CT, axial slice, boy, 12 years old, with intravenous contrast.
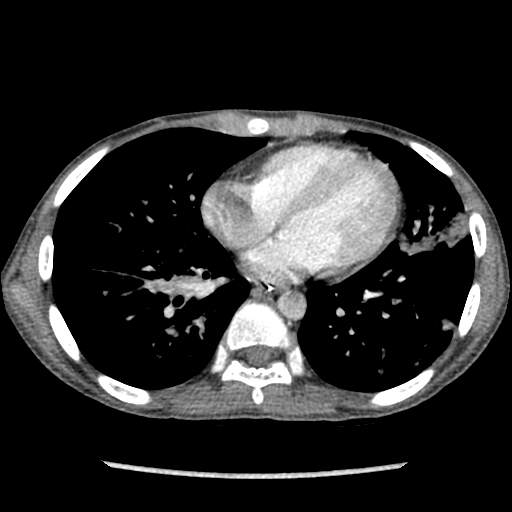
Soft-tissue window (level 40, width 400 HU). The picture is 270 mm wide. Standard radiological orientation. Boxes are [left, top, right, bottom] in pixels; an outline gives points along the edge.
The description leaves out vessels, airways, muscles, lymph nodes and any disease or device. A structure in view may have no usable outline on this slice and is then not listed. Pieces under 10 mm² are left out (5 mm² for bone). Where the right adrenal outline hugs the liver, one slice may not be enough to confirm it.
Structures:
Right lung: outline 173,128 198,128 234,138 260,138 264,141 263,145 226,167 205,188 197,207 203,231 227,253 233,270 228,275 213,276 206,267 190,265 168,277 142,277 115,269 90,269 115,274 127,282 128,278 142,282 119,293 118,297 140,290 146,290 155,298 163,294 167,304 161,313 167,321 188,303 197,304 239,279 249,285 249,291 233,312 211,356 196,373 174,385 145,389 101,371 78,346 54,296 54,227 64,201 105,156 133,140 with a hole 109,221 120,224 122,231 118,234 with a hole 147,263 156,271 141,272 139,269 with a hole 203,311 208,319 206,335 201,343 195,328 190,334 182,333 177,338 163,331 170,323 182,329; [176, 297, 181, 303]
Heart: outline 298,138 332,139 362,148 390,170 400,192 400,215 390,242 361,268 332,283 297,285 246,269 215,238 203,216 204,197 223,172 271,144
Spinal canal: [247, 346, 270, 365]
Esophagus: [256, 278, 279, 294]
Left lung: outline 466,237 471,239 473,248 471,284 459,320 454,322 446,316 438,323 433,322 435,328 448,332 450,337 445,348 426,367 406,381 378,391 339,387 316,372 298,340 298,331 308,309 306,293 311,288 342,283 371,263 393,242 409,257 432,252 440,243 452,249 with a hole 390,267 394,270 392,273 378,282 378,276 with a hole 366,287 386,288 388,291 380,298 361,304 361,292 with a hole 394,295 403,302 393,306 389,299 with a hole 339,305 346,311 342,318 335,314; outline 360,132 394,140 418,154 449,180 461,201 462,208 456,211 440,229 437,229 435,220 438,215 434,214 436,208 432,203 425,202 422,205 427,209 426,229 421,230 422,220 419,217 416,217 410,227 406,228 408,210 402,186 388,161 382,160 368,145 351,136
Skeleton: [38, 236, 53, 279]; outline 52,306 59,312 75,342 78,351 77,359 73,358 63,348 54,333 49,318 49,311; outline 103,149 105,150 105,152 98,161 75,185 64,199 59,204 56,205 54,203 54,199 64,180 81,163; outline 104,376 111,378 122,384 143,390 147,394 148,400 145,403 136,404 119,399 110,394 100,384 99,378; [214, 346, 225, 370]; outline 233,361 238,362 245,368 252,367 256,369 268,369 275,363 281,363 287,369 290,376 290,381 288,383 273,382 262,386 259,389 262,394 262,399 259,403 257,403 253,397 253,392 255,389 253,386 248,385 240,380 224,380 222,378 222,375; [227, 304, 288, 349]; [248, 119, 268, 133]; [290, 348, 301, 372]; outline 428,370 432,371 431,376 427,382 415,393 400,401 387,405 380,405 372,401 377,394 404,384; outline 412,143 422,145 435,153 448,165 452,172 451,174 449,175 435,167 413,148 411,145; outline 476,284 479,287 479,304 470,327 462,335 459,331 460,320 470,290; [469, 213, 486, 256]
Outer skin contour: outline 221,109 306,110 365,120 421,138 443,150 462,167 487,200 499,225 510,256 510,300 492,338 461,375 422,403 377,418 348,421 189,421 152,419 112,409 82,395 39,361 16,330 1,300 1,265 42,196 77,156 110,136 165,117